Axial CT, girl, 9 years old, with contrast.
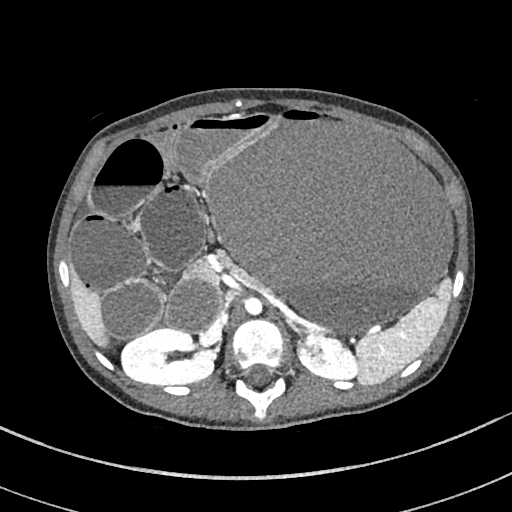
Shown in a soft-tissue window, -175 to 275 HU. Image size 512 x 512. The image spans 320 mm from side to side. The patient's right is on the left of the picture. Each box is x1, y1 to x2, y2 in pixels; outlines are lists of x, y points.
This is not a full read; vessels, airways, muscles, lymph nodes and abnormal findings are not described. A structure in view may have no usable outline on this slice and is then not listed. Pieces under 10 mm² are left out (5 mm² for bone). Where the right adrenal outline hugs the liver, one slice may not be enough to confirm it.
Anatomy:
Small intestine at outline [133, 138, 149, 142, 159, 152, 162, 160, 160, 177, 164, 183, 178, 185, 193, 194, 201, 211, 205, 237, 195, 258, 177, 271, 169, 272, 152, 262, 146, 266, 147, 278, 166, 294, 161, 317, 150, 329, 130, 338, 119, 338, 108, 332, 98, 296, 76, 273, 69, 235, 99, 169, 121, 143]; about 66.4 cm² on this slice. Liver at outline [70, 263, 75, 275, 97, 298, 101, 322, 108, 339, 104, 346, 97, 344, 91, 339, 82, 327, 77, 316, 71, 291]; about 5.6 cm² on this slice. Right kidney at outline [161, 329, 185, 333, 191, 337, 189, 344, 164, 351, 162, 356, 164, 363, 206, 358, 213, 364, 211, 374, 187, 384, 152, 384, 129, 377, 124, 371, 121, 360, 124, 347, 146, 334]; about 13.5 cm² on this slice. The large intestine is at outline [181, 122, 185, 123, 178, 131, 173, 140, 173, 152, 177, 164, 177, 171, 172, 175, 164, 177, 162, 175, 164, 170, 164, 161, 160, 150, 143, 136, 160, 128]; about 3.8 cm² on this slice. Duodenum: outline [186, 277, 203, 278, 212, 283, 221, 293, 222, 301, 219, 313, 214, 321, 202, 331, 190, 332, 173, 329, 165, 321, 168, 296, 174, 286]; outline [259, 113, 273, 115, 274, 122, 266, 130, 219, 159, 208, 172, 202, 185, 192, 183, 182, 174, 176, 158, 175, 142, 189, 123, 199, 118, 221, 120]; about 24.7 cm² on this slice. Pancreas: outline [203, 256, 205, 256, 208, 259, 211, 267, 219, 277, 218, 284, 200, 275, 182, 275, 183, 272, 193, 262]; outline [216, 248, 223, 250, 239, 267, 253, 276, 274, 293, 265, 291, 231, 273, 220, 262, 216, 253]; about 4.4 cm² on this slice. Stomach at outline [289, 109, 324, 112, 393, 138, 428, 169, 447, 201, 454, 239, 443, 277, 429, 294, 406, 312, 385, 323, 377, 323, 363, 333, 330, 329, 296, 311, 274, 288, 231, 255, 208, 206, 206, 185, 213, 168, 228, 155, 267, 133, 280, 114]; about 153.5 cm² on this slice. Spinal canal at x1=249 y1=365 x2=269 y2=385. Left adrenal gland: outline [286, 317, 297, 327, 303, 337, 299, 336, 288, 324, 285, 320]. The left kidney is at x1=296 y1=335 x2=357 y2=380; about 8.1 cm² on this slice. The spleen is at outline [446, 278, 451, 279, 449, 303, 441, 325, 428, 347, 387, 380, 375, 384, 361, 384, 358, 381, 357, 343, 367, 336, 394, 326, 429, 298]; about 17.6 cm² on this slice. The skeleton is at x1=59 y1=262 x2=68 y2=285; x1=96 y1=352 x2=113 y2=369; x1=164 y1=386 x2=189 y2=395; x1=233 y1=320 x2=282 y2=367; outline [280, 378, 283, 380, 284, 389, 266, 407, 265, 414, 261, 418, 255, 415, 256, 409, 251, 402, 236, 392, 236, 382, 238, 380, 241, 380, 248, 389, 260, 394, 272, 388]; x1=334 y1=381 x2=352 y2=389; x1=402 y1=360 x2=420 y2=376; x1=453 y1=272 x2=463 y2=296. Outer skin contour: outline [218, 88, 307, 88, 379, 104, 419, 124, 453, 161, 467, 187, 473, 213, 473, 292, 467, 317, 451, 353, 438, 374, 425, 386, 367, 413, 257, 433, 232, 433, 187, 427, 132, 411, 102, 390, 75, 361, 56, 321, 46, 266, 52, 217, 74, 165, 87, 144, 109, 124, 178, 96].